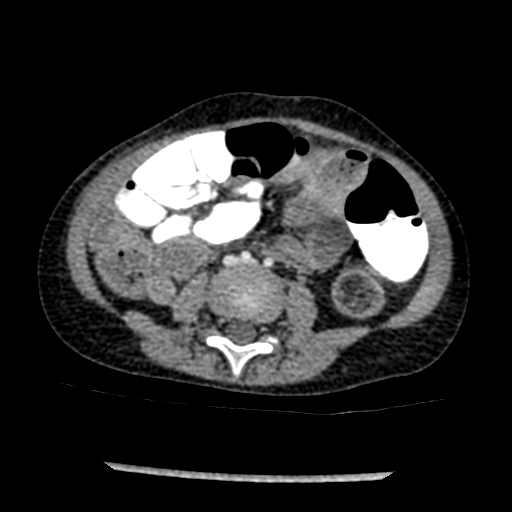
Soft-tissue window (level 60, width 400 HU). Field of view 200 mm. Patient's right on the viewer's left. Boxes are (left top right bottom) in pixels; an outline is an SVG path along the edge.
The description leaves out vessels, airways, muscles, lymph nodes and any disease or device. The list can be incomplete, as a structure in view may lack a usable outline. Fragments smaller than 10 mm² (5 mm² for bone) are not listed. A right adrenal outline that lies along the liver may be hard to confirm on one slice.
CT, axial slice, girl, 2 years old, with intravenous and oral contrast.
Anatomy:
Large intestine: outline M108 208L148 240L151 245L149 263L155 270L166 275L175 287L177 295L173 301L159 305L116 294L105 286L96 270L94 255L88 249L87 243L95 220Z; outline M297 136L309 138L315 147L323 150L339 146L357 145L369 156L363 179L345 191L340 204L331 201L315 187L313 183L316 170L315 164L307 156L294 153Z; outline M356 264H364L372 267L383 278L382 285L385 302L382 309L370 317L356 318L342 313L336 308L332 300V286L336 277L344 268Z; 15.5 cm²
Small intestine: outline M260 120L277 121L291 129V152L309 165L308 181L312 191L334 206H342L347 196L364 183L374 156L396 167L418 201L428 234L427 253L418 271L404 281L389 278L369 262L355 239L338 261L316 274L299 271L261 253V248L284 234L283 211L301 187L300 179L265 188L261 213L251 230L185 279H175L159 267L148 232L122 214L114 204L122 184L137 168L176 140Z; 45.4 cm²
Bones: outline M216 335L226 338L237 346H245L257 342H266L272 346V349L269 352L256 353L249 357L242 365L239 373L235 374L233 371L232 364L224 351L218 347L209 345L206 340L208 337Z; (264 305 275 313)
Skin surface: outline M232 92L317 96L344 104L378 126L441 187L457 213L465 236L469 254V295L453 340L430 365L408 375L327 395L264 397L117 371L83 357L56 334L40 301L38 252L46 223L64 191L93 160L113 146L195 102Z